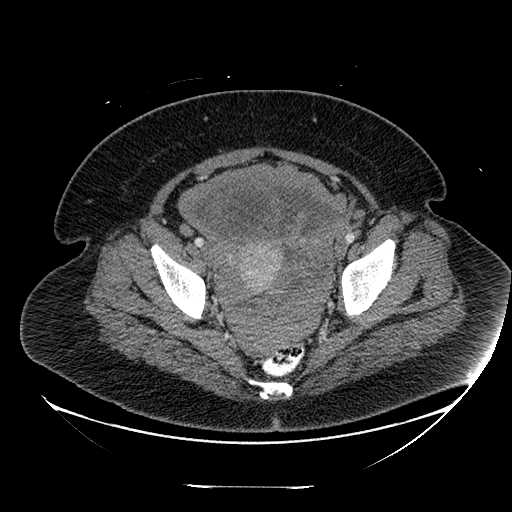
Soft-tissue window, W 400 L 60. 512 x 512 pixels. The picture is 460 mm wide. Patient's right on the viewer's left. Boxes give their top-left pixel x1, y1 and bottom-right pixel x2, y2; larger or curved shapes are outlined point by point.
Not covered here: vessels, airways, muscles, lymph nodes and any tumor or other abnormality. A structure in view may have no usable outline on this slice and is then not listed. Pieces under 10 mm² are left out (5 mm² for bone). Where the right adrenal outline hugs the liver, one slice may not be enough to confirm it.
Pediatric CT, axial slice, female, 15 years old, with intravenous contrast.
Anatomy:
Urinary bladder at outline [249, 179, 263, 182, 276, 192, 279, 200, 278, 214, 273, 224, 264, 232, 245, 240, 233, 239, 225, 235, 215, 225, 209, 213, 209, 204, 216, 193, 229, 182]. The rectum is at x1=261 y1=344 x2=304 y2=376. Uterus and cervix at x1=229 y1=239 x2=284 y2=294. Skeleton: outline [154, 245, 157, 245, 178, 264, 194, 272, 204, 282, 205, 303, 199, 318, 189, 316, 172, 301, 162, 282, 152, 256, 151, 248]; outline [250, 380, 262, 383, 286, 383, 292, 388, 292, 391, 291, 394, 288, 396, 283, 391, 279, 392, 275, 389, 272, 393, 267, 393, 266, 394, 268, 397, 264, 398, 260, 395, 260, 393, 263, 392, 265, 389, 257, 383, 251, 383, 249, 381]; outline [388, 239, 392, 240, 395, 245, 390, 278, 367, 309, 359, 314, 350, 315, 344, 305, 342, 273, 349, 264, 364, 257]. The outer skin contour is at outline [271, 88, 308, 90, 343, 98, 376, 112, 408, 133, 428, 153, 443, 176, 446, 192, 434, 206, 435, 210, 489, 247, 510, 268, 511, 287, 500, 332, 492, 355, 477, 379, 464, 391, 424, 399, 371, 421, 336, 431, 264, 438, 317, 432, 217, 434, 244, 438, 241, 438, 185, 431, 137, 417, 88, 395, 34, 362, 21, 343, 21, 313, 34, 287, 79, 251, 76, 244, 58, 240, 53, 224, 63, 192, 87, 154, 120, 126, 159, 106, 210, 92].